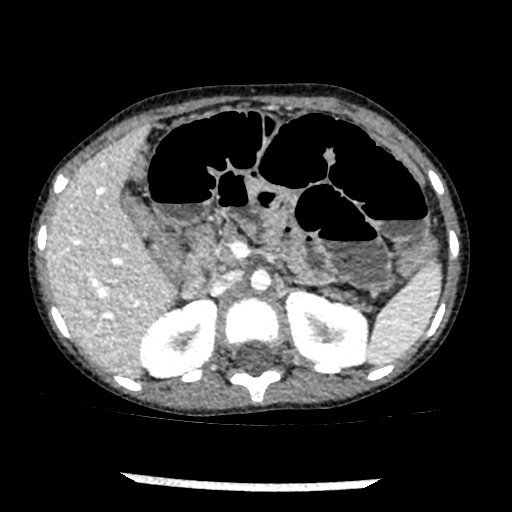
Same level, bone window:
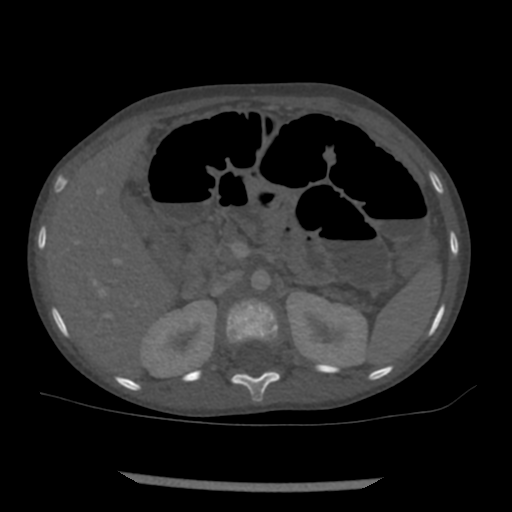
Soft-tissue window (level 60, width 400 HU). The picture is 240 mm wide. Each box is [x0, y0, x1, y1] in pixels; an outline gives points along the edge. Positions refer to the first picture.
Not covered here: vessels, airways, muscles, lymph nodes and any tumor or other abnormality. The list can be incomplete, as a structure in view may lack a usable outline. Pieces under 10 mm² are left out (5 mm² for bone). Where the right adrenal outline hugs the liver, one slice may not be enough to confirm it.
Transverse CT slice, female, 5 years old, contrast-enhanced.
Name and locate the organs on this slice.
- Spinal canal: outline 247,342 261,342 268,345 271,348 273,358 270,364 263,370 246,371 237,365 234,359 234,353 240,345
- Liver: outline 148,123 150,129 129,166 119,202 145,248 174,285 177,295 143,333 138,345 138,360 143,374 130,377 96,365 73,339 52,291 48,246 54,212 73,174 97,153
- Spleen: outline 434,256 441,265 440,291 423,331 414,343 397,357 384,363 369,363 367,353 378,314
- Pancreas: outline 227,230 237,231 247,238 246,242 237,240 230,247 232,254 240,261 240,263 237,265 228,265 222,263 216,259 213,253 214,247; outline 325,286 350,290 356,293 363,300 374,306 374,309 366,311 339,299 324,295 320,292 320,290
- Duodenum: outline 202,224 209,224 214,231 215,238 211,248 211,254 216,264 216,272 206,292 196,297 184,298 181,296 180,291 186,278 185,260 191,249 184,232 188,228
- Small intestine: outline 229,109 260,110 280,120 306,112 337,116 360,126 405,166 425,195 430,228 420,246 407,253 399,252 391,240 381,237 391,256 392,276 387,286 376,290 360,289 337,275 320,285 300,283 272,249 255,241 214,200 207,213 192,223 173,226 158,218 146,186 146,169 156,144 175,126
- Large intestine: outline 124,190 138,197 151,210 162,230 176,234 184,244 187,252 183,259 184,277 179,287 154,258 148,249 148,242 139,234 124,210 121,202; outline 145,142 149,144 150,151 146,159 144,176 140,181 135,181 128,178 128,174 138,152; outline 370,132 373,132 389,140 399,147 422,173 425,178 425,183 422,184 408,166 395,153 376,140 370,134; outline 432,234 438,241 437,253 431,255 411,276 401,276 396,271 395,262 400,257 418,250 427,238
- Left adrenal gland: [276, 284, 296, 298]
- Right kidney: outline 202,299 209,300 217,309 213,346 208,358 200,366 180,375 154,377 140,359 140,345 145,333 167,312
- Left kidney: outline 297,291 350,306 363,315 367,325 367,337 362,363 351,366 323,363 299,352 292,337 286,311 286,299
- Bones: [37, 225, 47, 249]; [51, 307, 69, 337]; [54, 174, 67, 192]; [114, 376, 141, 391]; [181, 369, 201, 381]; outline 250,298 265,302 275,312 278,324 277,337 270,341 253,338 231,343 228,341 225,331 228,315 236,305 239,305 244,299 247,300; outline 267,371 276,371 280,375 280,377 278,380 271,382 267,386 263,393 261,401 254,401 249,390 245,386 240,384 234,384 230,380 235,373 246,373 252,377 259,377 264,372; [314, 362, 341, 373]; [368, 365, 393, 380]; [427, 304, 444, 336]; [428, 171, 443, 194]; [449, 231, 458, 256]
- Skin surface: outline 278,83 327,84 368,98 406,126 444,168 459,197 469,237 467,282 451,328 432,355 409,375 381,391 338,407 199,417 149,409 115,395 68,360 54,342 37,309 28,270 28,241 32,216 44,184 74,147 136,102 193,87